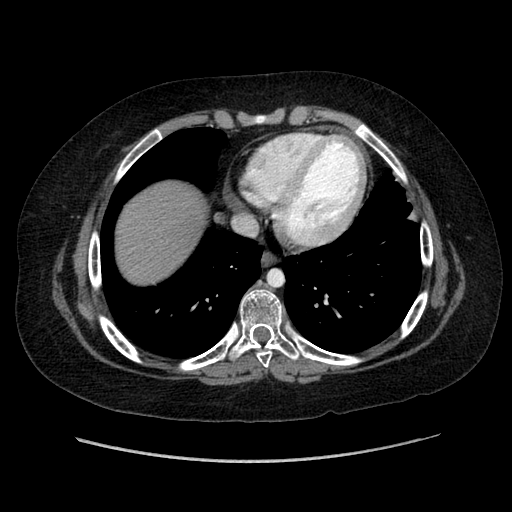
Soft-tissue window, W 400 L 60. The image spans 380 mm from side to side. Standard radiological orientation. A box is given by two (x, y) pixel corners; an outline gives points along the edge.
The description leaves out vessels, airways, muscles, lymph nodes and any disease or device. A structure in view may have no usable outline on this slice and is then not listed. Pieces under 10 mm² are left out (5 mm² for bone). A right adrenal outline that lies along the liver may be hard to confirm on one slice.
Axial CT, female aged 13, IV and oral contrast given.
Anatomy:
- Right breast: outline (203, 77) (210, 77) (217, 83) (219, 98) (214, 105) (171, 116) (107, 155) (95, 152) (90, 146) (87, 138) (88, 125) (116, 102) (152, 86)
- Right lung: outline (188, 128) (213, 128) (225, 135) (217, 152) (213, 181) (209, 187) (203, 188) (187, 179) (163, 177) (148, 183) (122, 204) (113, 224) (112, 236) (113, 263) (119, 276) (135, 288) (156, 287) (191, 258) (209, 229) (232, 232) (254, 241) (261, 248) (261, 271) (241, 296) (229, 326) (215, 343) (196, 355) (170, 357) (138, 344) (116, 322) (102, 282) (100, 232) (112, 194) (125, 174) (167, 136)
- Liver: outline (165, 180) (179, 180) (200, 189) (208, 202) (211, 219) (192, 251) (173, 271) (155, 283) (138, 285) (126, 279) (118, 266) (115, 252) (117, 221) (131, 199)
- Heart: outline (321, 125) (341, 126) (353, 132) (364, 144) (371, 161) (371, 189) (350, 224) (333, 239) (294, 253) (268, 247) (235, 232) (226, 219) (222, 194) (226, 174) (238, 151) (248, 142) (271, 132)
- Spinal canal: (254, 326)-(270, 341)
- Esophagus: (262, 253)-(275, 266)
- Left lung: outline (386, 171) (403, 189) (405, 200) (411, 207) (406, 219) (414, 222) (419, 232) (419, 287) (405, 316) (386, 337) (359, 351) (330, 351) (306, 338) (290, 318) (284, 303) (286, 276) (282, 265) (289, 256) (298, 256) (339, 238) (353, 224) with a hole (324, 293) (328, 294) (330, 304) (338, 310) (341, 318) (322, 303)
- Left breast: outline (325, 73) (356, 76) (402, 96) (437, 126) (444, 138) (442, 149) (430, 156) (413, 155) (396, 147) (357, 117) (323, 106) (316, 98) (315, 86) (318, 78)
- Skeleton: (88, 234)-(100, 286); outline (101, 317) (108, 320) (130, 343) (135, 349) (136, 356) (139, 361) (135, 361) (127, 357) (114, 346) (102, 328) (100, 322); outline (154, 130) (157, 130) (159, 132) (161, 138) (137, 158) (117, 179) (116, 177) (118, 170) (120, 168) (122, 161) (130, 151) (131, 147) (135, 146); outline (234, 324) (237, 328) (237, 334) (228, 346) (227, 351) (222, 358) (195, 369) (186, 370) (181, 367) (182, 363) (186, 360) (194, 358) (206, 352) (217, 344) (229, 332); outline (252, 288) (268, 290) (277, 298) (281, 307) (279, 332) (294, 346) (297, 343) (284, 329) (286, 324) (289, 324) (300, 337) (313, 345) (327, 352) (355, 358) (358, 361) (346, 365) (331, 364) (306, 357) (301, 351) (295, 359) (292, 359) (279, 349) (265, 346) (271, 334) (263, 325) (257, 326) (252, 333) (253, 338) (260, 346) (258, 348) (250, 347) (237, 357) (232, 358) (229, 355) (230, 350) (243, 334) (240, 303) (244, 295); (256, 116)-(264, 121); (257, 351)-(271, 366); outline (361, 125) (363, 125) (394, 154) (403, 168) (405, 180) (397, 174) (389, 163) (376, 150) (374, 151) (374, 149) (356, 133) (356, 130) with a hole (372, 136) (382, 145) (381, 151) (368, 139); outline (424, 293) (426, 294) (426, 301) (419, 319) (412, 329) (407, 334) (402, 336) (402, 324) (408, 312) (416, 299) (421, 294); outline (423, 224) (428, 228) (431, 237) (433, 252) (431, 262) (429, 264) (426, 264) (422, 261) (420, 242) (421, 229) (421, 243) (423, 246) (423, 254) (428, 259) (430, 253) (428, 231)
- Outer skin contour: outline (300, 70) (350, 74) (399, 94) (441, 131) (475, 179) (493, 223) (502, 273) (497, 320) (489, 344) (476, 365) (437, 393) (347, 413) (327, 413) (291, 421) (254, 421) (253, 424) (246, 424) (244, 420) (221, 423) (180, 421) (122, 413) (86, 401) (46, 378) (24, 349) (16, 324) (15, 305) (19, 284) (18, 222) (34, 182) (50, 159) (94, 117) (146, 88) (190, 78)